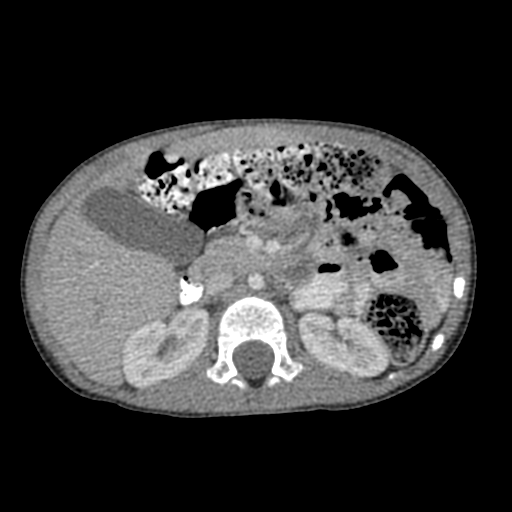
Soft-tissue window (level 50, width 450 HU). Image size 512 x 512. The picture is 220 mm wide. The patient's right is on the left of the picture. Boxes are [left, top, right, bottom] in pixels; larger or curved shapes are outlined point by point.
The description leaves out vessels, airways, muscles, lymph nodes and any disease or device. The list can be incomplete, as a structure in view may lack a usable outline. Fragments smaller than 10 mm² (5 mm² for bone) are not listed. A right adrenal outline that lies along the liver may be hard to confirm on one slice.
Axial CT, male aged 2, IV and oral contrast given.
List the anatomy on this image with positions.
The liver is at outline 77,196 81,199 81,212 98,231 124,246 160,256 172,266 177,279 177,300 168,316 164,319 145,318 125,335 120,353 123,381 118,385 90,378 72,361 56,338 43,304 41,263 44,250 54,223; outline 244,126 295,128 304,130 306,134 298,142 248,145 190,157 179,156 174,153 174,148 181,141 188,138. Gallbladder at outline 104,185 117,188 165,216 197,227 202,233 197,254 185,263 178,263 158,253 123,243 105,233 89,219 83,206 87,194. Right kidney at outline 188,307 203,308 208,314 207,333 197,357 184,371 158,383 146,387 132,385 126,379 122,360 123,345 128,334 146,320 167,323 180,310. The large intestine is at outline 313,139 340,142 391,161 419,184 447,221 452,248 451,284 439,321 427,333 425,345 412,363 396,365 382,337 352,312 350,266 343,255 328,251 318,253 309,259 301,273 293,275 286,268 291,255 288,239 243,222 206,230 158,209 136,191 140,166 152,147 164,148 177,158 195,159 245,148 294,145; [178, 273, 203, 305]. Duodenum at outline 225,238 237,238 246,247 265,254 287,253 279,260 273,270 254,269 247,271 237,276 221,289 209,294 206,283 192,273 189,268 202,255 206,244. The small intestine is at outline 325,253 338,256 346,263 349,313 343,316 335,317 329,311 320,309 302,309 299,311 294,309 296,288 305,280 315,259. Left kidney at outline 311,312 325,314 334,322 342,317 349,317 367,325 378,337 387,353 388,364 385,369 376,375 362,377 338,371 310,353 302,343 298,323 304,314. The bones are at outline 246,297 256,297 270,302 279,313 286,338 287,354 294,363 301,365 301,369 290,380 282,379 279,383 269,383 275,359 274,351 268,343 260,339 247,339 233,349 232,362 237,373 227,381 220,383 208,376 207,371 218,360 218,338 222,317 231,305; [232, 379, 242, 386]; [432, 334, 443, 349]; [454, 277, 464, 297]. The skin surface is at outline 234,118 328,120 381,130 417,149 447,179 471,223 476,251 476,281 463,336 450,357 434,373 401,393 356,408 194,418 136,411 85,397 66,386 49,369 29,333 20,285 28,232 46,198 79,164 117,142 171,126.